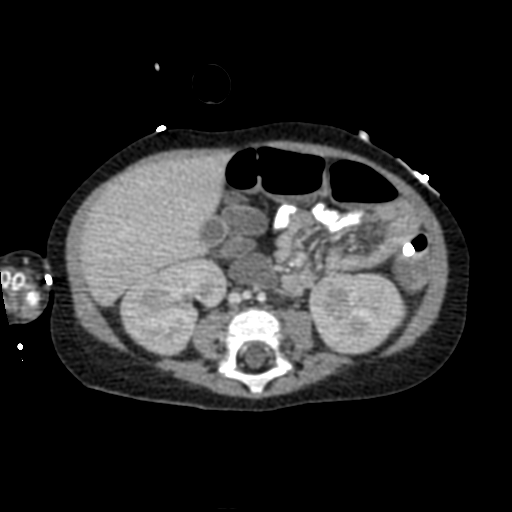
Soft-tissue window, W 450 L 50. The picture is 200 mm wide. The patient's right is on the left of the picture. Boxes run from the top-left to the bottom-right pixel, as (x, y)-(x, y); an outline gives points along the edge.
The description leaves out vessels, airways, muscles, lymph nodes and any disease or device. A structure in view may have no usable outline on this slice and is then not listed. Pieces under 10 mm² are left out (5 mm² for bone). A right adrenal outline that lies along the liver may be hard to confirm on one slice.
Transverse CT slice, female, younger than 2 years, IV contrast given.
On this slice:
- Liver: outline (225, 152) (229, 156) (223, 166) (216, 207) (212, 214) (201, 220) (197, 232) (197, 240) (204, 253) (150, 269) (135, 278) (111, 305) (99, 305) (86, 285) (79, 258) (82, 227) (95, 200) (121, 176) (144, 164); about 21.2 cm² on this slice
- Right kidney: outline (191, 258) (206, 259) (217, 265) (225, 275) (227, 290) (223, 299) (211, 308) (205, 307) (191, 294) (195, 323) (188, 342) (175, 355) (159, 355) (137, 343) (127, 333) (120, 318) (120, 304) (126, 291) (142, 276); about 10.5 cm² on this slice
- Gallbladder: (199, 216)-(226, 247); about 1.1 cm² on this slice
- Large intestine: outline (253, 145) (272, 145) (367, 163) (385, 175) (397, 187) (400, 196) (375, 207) (346, 208) (321, 195) (311, 203) (299, 206) (277, 201) (262, 193) (249, 194) (250, 203) (269, 220) (256, 246) (271, 258) (277, 282) (272, 289) (236, 283) (227, 276) (231, 262) (214, 256) (228, 233) (222, 216) (224, 171) (232, 154); (391, 255)-(429, 293); about 19.9 cm² on this slice
- Small intestine: outline (402, 198) (411, 204) (425, 228) (430, 243) (428, 255) (395, 253) (370, 269) (324, 273) (300, 297) (289, 297) (282, 292) (271, 252) (272, 220) (279, 203) (303, 208) (325, 200) (339, 210) (371, 210); about 15.5 cm² on this slice
- Left kidney: outline (357, 273) (377, 274) (391, 281) (399, 291) (406, 310) (396, 329) (378, 346) (362, 354) (344, 354) (329, 348) (322, 339) (310, 313) (309, 296) (314, 285) (325, 276); about 9.5 cm² on this slice
- Skeleton: (1, 271)-(9, 286); (12, 274)-(24, 289); (27, 292)-(37, 304); outline (250, 310) (264, 311) (277, 321) (278, 330) (275, 333) (278, 342) (277, 350) (291, 366) (284, 373) (268, 379) (262, 385) (261, 390) (255, 392) (244, 381) (228, 377) (219, 370) (221, 364) (227, 360) (229, 355) (226, 339) (229, 335) (230, 324) (237, 315) with a hole (252, 339) (259, 339) (268, 343) (276, 353) (278, 365) (263, 374) (255, 376) (242, 374) (234, 369) (236, 351) (244, 341)
- Outer skin contour: outline (280, 122) (323, 124) (364, 136) (420, 173) (455, 218) (469, 259) (466, 317) (452, 353) (425, 380) (402, 391) (375, 398) (267, 411) (207, 410) (142, 401) (84, 384) (62, 362) (43, 325) (16, 319) (1, 307) (4, 302) (0, 282) (1, 254) (39, 245) (73, 192) (124, 147) (165, 128) (237, 130)